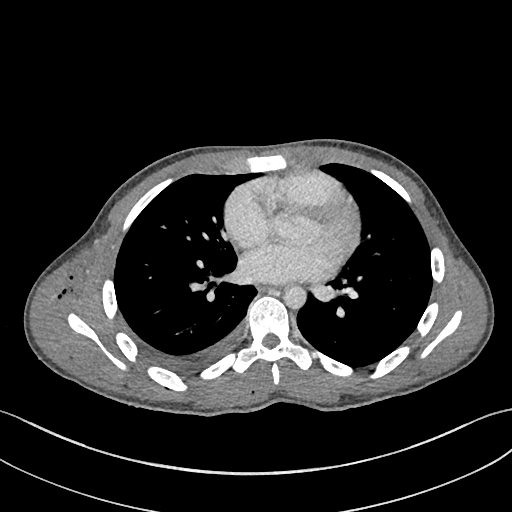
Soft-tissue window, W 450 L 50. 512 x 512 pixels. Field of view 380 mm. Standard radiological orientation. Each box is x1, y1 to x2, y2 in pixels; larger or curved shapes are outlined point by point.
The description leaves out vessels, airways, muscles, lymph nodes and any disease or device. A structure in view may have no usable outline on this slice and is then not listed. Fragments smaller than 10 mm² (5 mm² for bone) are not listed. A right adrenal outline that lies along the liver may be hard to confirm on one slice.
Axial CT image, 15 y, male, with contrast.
Anatomy:
Right lung at outline [192, 174, 248, 174, 251, 177, 229, 192, 221, 208, 219, 235, 233, 249, 237, 259, 235, 266, 222, 275, 214, 275, 210, 271, 201, 282, 189, 281, 189, 290, 204, 291, 209, 302, 216, 298, 215, 290, 224, 282, 252, 286, 256, 293, 245, 314, 220, 339, 191, 353, 167, 353, 145, 341, 128, 324, 116, 298, 114, 270, 124, 238, 139, 214, 163, 190] with a hole [213, 215, 218, 220, 217, 228, 211, 220] with a hole [203, 231, 210, 237, 208, 241, 201, 236] with a hole [197, 259, 204, 263, 202, 269, 195, 264]. Heart: outline [296, 170, 315, 170, 333, 178, 350, 195, 358, 212, 359, 233, 354, 250, 332, 276, 321, 281, 272, 281, 258, 275, 236, 253, 225, 225, 226, 203, 239, 186, 258, 178]. The esophagus is at x1=259 y1=285 x2=283 y2=294. Spinal canal at x1=263 y1=333 x2=278 y2=348. Left lung at outline [327, 164, 343, 164, 364, 170, 386, 184, 405, 201, 429, 247, 431, 290, 417, 324, 392, 351, 366, 365, 349, 365, 323, 353, 298, 327, 298, 313, 310, 296, 320, 302, 329, 302, 339, 296, 352, 300, 359, 297, 343, 272, 350, 268, 348, 263, 358, 247, 372, 236, 365, 232, 360, 206, 346, 185, 322, 168] with a hole [357, 275, 363, 276, 360, 282, 355, 280] with a hole [339, 305, 346, 312, 343, 318, 335, 314]; x1=332 y1=279 x2=343 y2=289. The bones are at outline [72, 313, 84, 322, 95, 333, 103, 347, 109, 353, 125, 365, 124, 369, 118, 367, 93, 339, 75, 331, 70, 326, 68, 322, 68, 316]; x1=102 y1=280 x2=116 y2=318; outline [119, 333, 124, 333, 135, 344, 137, 352, 135, 355, 135, 359, 133, 361, 128, 359, 120, 349, 116, 341, 116, 336]; outline [168, 179, 170, 179, 171, 181, 146, 204, 129, 225, 124, 229, 125, 219, 134, 205, 154, 186]; outline [151, 367, 159, 367, 174, 373, 186, 386, 186, 388, 181, 391, 177, 391, 158, 383, 148, 373, 148, 370]; outline [263, 297, 274, 298, 285, 308, 288, 322, 287, 337, 295, 346, 307, 351, 311, 358, 308, 368, 302, 369, 286, 356, 276, 360, 258, 358, 242, 372, 236, 371, 231, 365, 214, 378, 203, 378, 202, 372, 216, 362, 229, 354, 233, 354, 237, 358, 241, 350, 251, 346, 254, 339, 249, 325, 249, 310, 251, 305] with a hole [269, 331, 280, 339, 279, 344, 271, 349, 264, 347, 261, 343, 262, 338]; x1=248 y1=155 x2=285 y2=171; x1=272 y1=364 x2=279 y2=383; outline [315, 352, 319, 352, 349, 367, 351, 369, 351, 373, 346, 376, 333, 374, 324, 367, 320, 358, 317, 355, 313, 356]; outline [402, 347, 407, 347, 409, 349, 408, 353, 393, 369, 379, 377, 371, 377, 376, 371, 377, 366, 382, 359, 395, 350]; outline [372, 170, 380, 171, 396, 181, 407, 192, 410, 199, 409, 201, 375, 175, 372, 172]; outline [433, 303, 437, 304, 437, 315, 429, 330, 424, 335, 422, 335, 418, 329, 418, 324, 426, 309]; outline [457, 311, 461, 312, 461, 317, 457, 327, 450, 334, 439, 341, 428, 354, 422, 357, 421, 355, 423, 351, 438, 336]; x1=431 y1=248 x2=444 y2=282. Skin surface at outline [317, 139, 345, 140, 381, 150, 413, 170, 431, 191, 480, 269, 491, 294, 491, 332, 471, 362, 415, 391, 347, 409, 328, 411, 282, 402, 242, 413, 196, 415, 147, 409, 105, 397, 58, 374, 35, 354, 24, 328, 24, 312, 32, 287, 44, 270, 82, 236, 114, 192, 137, 172, 161, 158, 190, 148, 269, 146].